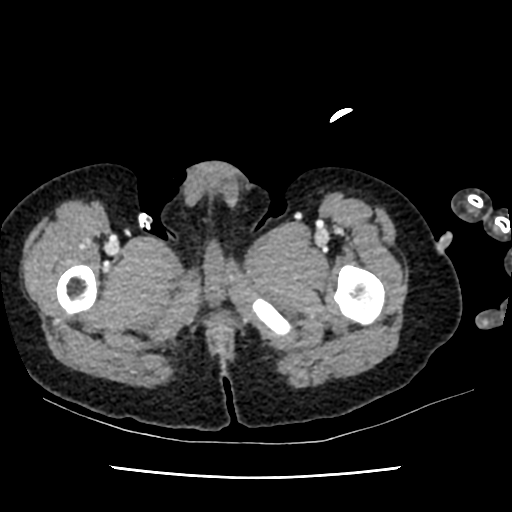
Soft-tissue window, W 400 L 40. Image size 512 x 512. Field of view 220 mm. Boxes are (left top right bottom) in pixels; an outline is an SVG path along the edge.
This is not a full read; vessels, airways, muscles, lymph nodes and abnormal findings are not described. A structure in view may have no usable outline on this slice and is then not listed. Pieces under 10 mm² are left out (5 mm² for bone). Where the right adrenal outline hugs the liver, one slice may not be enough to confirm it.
Pediatric CT, axial slice, male under 2 years old, with intravenous contrast.
On this slice:
- Upper right femur: (57 265 96 311)
- Gonads: (183 166 207 206); (222 176 239 207)
- Upper left femur: (334 265 384 325)
- Remaining bones: outline M257 299H261L270 304L288 323L289 330L287 332L284 334H278L259 318L252 307L253 303Z; (468 195 482 207); (495 217 508 232)
- Body surface (skin): outline M196 162H223L246 175L265 192L268 217L277 216L284 210L283 193L299 176L318 168L357 170L392 186L447 243L461 292V317L454 331L402 387L343 415L305 423L277 427L234 424L205 433L178 431L99 415L53 395L28 370L1 306L4 302L0 271L1 218L33 190L61 174L92 164H113L128 171L135 181L139 200L138 223L162 238L166 234L162 207L186 176L185 168Z; outline M466 192H477L486 196L495 205L510 215V218L508 219L510 221L511 229V240L508 243L510 247V259L506 246L500 239L463 219L458 214L456 202L459 196Z